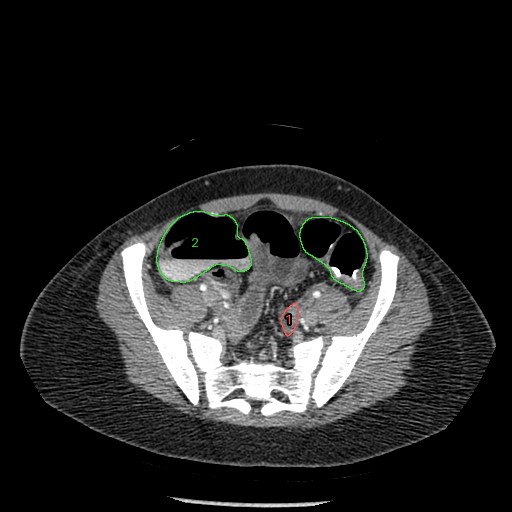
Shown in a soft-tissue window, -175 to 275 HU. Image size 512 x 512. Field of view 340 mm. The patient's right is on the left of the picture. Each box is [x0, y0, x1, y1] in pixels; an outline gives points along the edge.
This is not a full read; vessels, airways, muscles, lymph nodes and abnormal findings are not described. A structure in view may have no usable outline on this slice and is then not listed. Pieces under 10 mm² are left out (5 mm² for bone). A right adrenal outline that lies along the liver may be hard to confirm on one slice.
Axial CT, female, 10 years old, contrast-enhanced.
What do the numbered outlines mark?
1: gonad (ovary)
2: large intestine
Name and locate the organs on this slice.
[{"structure": "small intestine", "location": ["outline 264,208 282,212 293,223 300,251 307,262 307,273 294,287 270,284 258,321 237,344 232,345 222,302 211,287 208,275 216,268 230,270 239,279 240,294 244,294 254,265 254,251 242,231 242,224 248,214"]},
{"structure": "large intestine", "location": ["outline 193,211 227,214 235,220 237,235 245,241 250,254 251,265 248,269 237,271 227,265 216,264 185,282 168,280 160,273 156,256 164,233 178,217", "outline 311,217 335,218 358,231 367,253 362,271 363,289 356,291 336,281 323,263 305,252 299,232 305,220"]},
{"structure": "gonad (ovary)", "location": ["[281, 303, 298, 336]"]},
{"structure": "bones", "location": ["outline 137,243 142,243 146,249 142,259 141,279 147,310 157,327 166,330 178,329 182,332 182,337 186,343 187,357 197,375 199,394 195,404 172,377 131,299 126,285 122,252 127,247", "outline 191,332 211,337 220,343 222,348 219,361 226,368 244,362 293,370 294,347 321,337 321,353 311,373 305,409 284,409 265,415 261,410 271,400 249,396 242,387 235,387 220,400 241,399 250,406 247,413 226,405 211,407 205,385 206,373 198,366 191,352 188,339 with a hole 273,389 280,389 287,394 291,403 285,404 270,398 269,393", "outline 384,250 388,250 398,257 396,285 392,301 367,339 349,375 336,392 318,406 312,393 314,381 322,367 325,353 334,336 357,335 365,328 379,291 381,282 380,254"]},
{"structure": "skin surface", "location": ["outline 263,164 315,168 357,186 424,240 469,291 491,329 493,348 477,383 451,420 420,441 349,465 239,467 157,455 98,433 51,406 26,368 20,340 33,303 55,274 105,228 168,190 219,170"]}]